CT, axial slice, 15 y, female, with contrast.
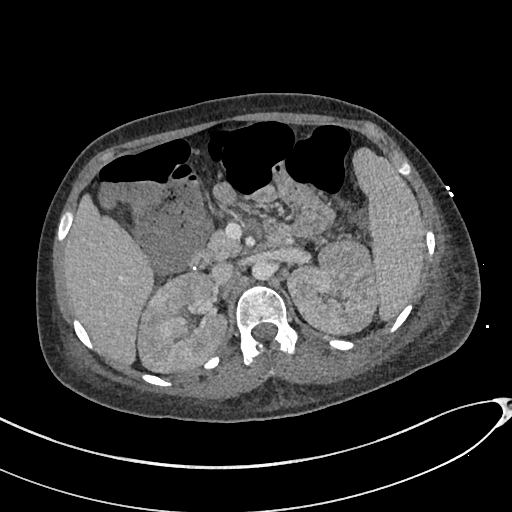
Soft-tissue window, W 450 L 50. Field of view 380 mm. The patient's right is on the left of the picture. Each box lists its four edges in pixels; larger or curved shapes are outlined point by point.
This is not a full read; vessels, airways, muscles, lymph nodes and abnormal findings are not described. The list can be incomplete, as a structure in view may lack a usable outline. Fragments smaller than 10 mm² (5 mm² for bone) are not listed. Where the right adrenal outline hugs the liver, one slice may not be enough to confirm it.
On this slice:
The liver is at outline (86, 194) (102, 216) (115, 220) (132, 237) (153, 275) (153, 287) (137, 318) (135, 356) (129, 365) (116, 363) (97, 350) (66, 294) (64, 251) (78, 205). The large intestine is at outline (177, 137) (184, 137) (191, 144) (193, 165) (214, 226) (204, 245) (189, 259) (186, 270) (159, 277) (131, 232) (127, 206) (119, 203) (109, 209) (101, 207) (95, 182) (98, 170) (109, 160); outline (263, 120) (291, 124) (299, 137) (308, 134) (318, 124) (331, 123) (347, 128) (353, 143) (345, 163) (343, 189) (330, 196) (308, 183) (298, 183) (287, 174) (282, 161) (272, 168) (273, 178) (265, 187) (249, 195) (233, 189) (222, 171) (205, 155) (208, 136) (223, 126). Right kidney: outline (186, 272) (204, 272) (213, 283) (209, 295) (185, 306) (183, 317) (188, 329) (194, 330) (207, 315) (221, 315) (227, 322) (225, 336) (218, 348) (199, 366) (182, 373) (153, 372) (142, 364) (138, 354) (140, 319) (153, 294) (165, 283). Duodenum: outline (205, 248) (210, 250) (213, 255) (212, 263) (203, 270) (192, 271) (189, 266) (191, 260) (196, 254). Pancreas: outline (220, 228) (229, 238) (239, 240) (242, 243) (242, 247) (240, 252) (235, 257) (217, 262) (215, 260) (214, 253) (206, 245) (210, 235). The small intestine is at outline (279, 163) (293, 183) (308, 186) (319, 194) (332, 208) (336, 217) (326, 232) (307, 243) (264, 250) (257, 246) (252, 231) (246, 225) (247, 219) (254, 217) (261, 221) (269, 216) (285, 224) (291, 224) (294, 216) (289, 205) (279, 197) (265, 203) (237, 199) (229, 205) (218, 201) (211, 189) (216, 182) (222, 180) (238, 195) (249, 197) (273, 183) (273, 169). The spinal canal is at outline (265, 322) (271, 323) (276, 327) (276, 335) (270, 341) (261, 342) (256, 340) (252, 336) (252, 328) (257, 324). Left kidney at outline (344, 239) (360, 242) (369, 253) (376, 306) (371, 321) (365, 327) (351, 334) (333, 335) (308, 323) (294, 304) (286, 280) (303, 265) (319, 267) (320, 249) (328, 243). Spleen: outline (359, 147) (366, 147) (385, 158) (401, 176) (417, 200) (426, 231) (425, 258) (419, 284) (401, 311) (387, 321) (378, 315) (379, 295) (368, 233) (369, 200) (360, 188) (352, 166) (353, 153). Skeleton: outline (68, 213) (71, 215) (71, 224) (66, 236) (60, 239) (58, 237) (59, 226) (62, 218); outline (75, 321) (79, 322) (85, 330) (89, 338) (91, 347) (87, 346) (78, 337) (74, 328); outline (144, 375) (156, 376) (168, 382) (169, 385) (164, 386) (150, 383) (143, 378); left=204, top=357, right=218, bottom=368; outline (256, 286) (268, 288) (281, 298) (285, 307) (287, 323) (297, 337) (293, 351) (289, 353) (280, 348) (281, 345) (275, 338) (278, 327) (274, 323) (270, 321) (261, 324) (257, 323) (250, 330) (250, 334) (256, 341) (255, 348) (258, 353) (246, 364) (240, 346) (241, 334) (237, 325) (236, 312) (242, 295); left=330, top=340, right=352, bottom=349; outline (409, 305) (411, 306) (409, 313) (405, 319) (392, 331) (391, 329) (398, 316); left=400, top=164, right=409, bottom=173; left=427, top=232, right=434, bottom=254. Outer skin contour: outline (263, 92) (314, 94) (360, 106) (386, 120) (424, 156) (451, 193) (477, 260) (479, 308) (468, 336) (451, 354) (410, 375) (342, 403) (294, 417) (222, 424) (164, 416) (144, 417) (111, 409) (76, 393) (55, 376) (46, 362) (36, 317) (36, 270) (42, 228) (66, 173) (90, 143) (123, 124) (208, 100).